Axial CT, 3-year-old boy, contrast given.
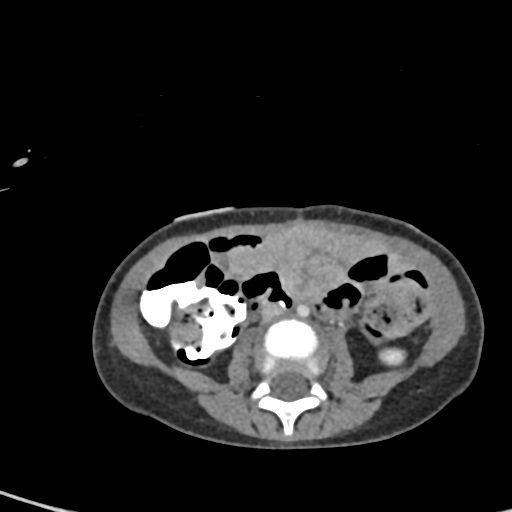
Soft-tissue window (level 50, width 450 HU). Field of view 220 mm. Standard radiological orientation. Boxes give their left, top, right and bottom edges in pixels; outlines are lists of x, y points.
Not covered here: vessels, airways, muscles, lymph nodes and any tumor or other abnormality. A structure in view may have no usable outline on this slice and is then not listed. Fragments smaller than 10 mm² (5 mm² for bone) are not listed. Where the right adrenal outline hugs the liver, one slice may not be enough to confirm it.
Anatomy:
[{"structure": "large intestine", "location": ["outline (196, 240) (205, 242) (214, 262) (238, 281) (238, 291) (247, 303) (247, 316) (238, 339) (202, 369) (179, 364) (166, 331) (150, 325) (139, 307) (147, 277) (164, 263) (171, 252)", "outline (401, 264) (412, 264) (427, 275) (433, 289) (433, 309) (429, 317) (410, 333) (380, 344) (373, 344) (359, 327) (360, 317) (375, 287)"]},
{"structure": "small intestine", "location": ["outline (297, 224) (364, 234) (384, 242) (395, 252) (396, 266) (371, 288) (353, 319) (321, 321) (303, 302) (287, 313) (273, 303) (266, 303) (249, 316) (248, 300) (240, 291) (240, 281) (214, 260) (208, 246) (208, 240) (220, 234)"]},
{"structure": "left kidney", "location": ["left=379, top=348, right=406, bottom=366"]},
{"structure": "bones", "location": ["outline (262, 383) (265, 383) (267, 385) (268, 394) (272, 398) (286, 402) (293, 402) (310, 396) (312, 393) (312, 388) (315, 385) (319, 386) (325, 395) (315, 406) (302, 411) (295, 418) (291, 431) (289, 433) (286, 433) (279, 416) (275, 412) (260, 406) (258, 399) (254, 396) (254, 392)", "left=265, top=320, right=316, bottom=367"]},
{"structure": "skin surface", "location": ["outline (306, 205) (339, 205) (399, 219) (428, 234) (454, 255) (473, 285) (483, 317) (480, 359) (467, 387) (426, 421) (398, 435) (358, 445) (311, 449) (250, 448) (209, 441) (174, 429) (120, 403) (99, 376) (92, 336) (104, 288) (125, 257) (153, 232) (188, 214) (224, 207)"]}]